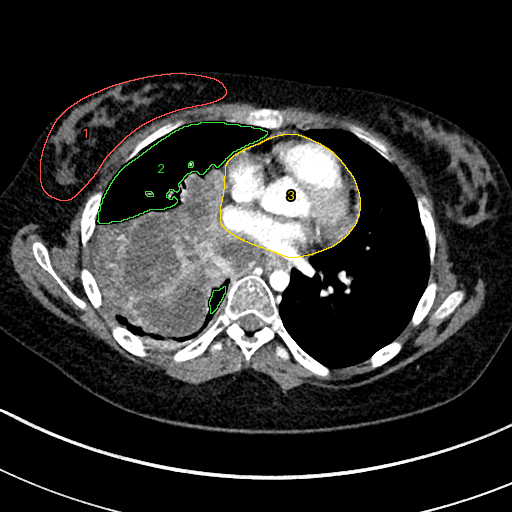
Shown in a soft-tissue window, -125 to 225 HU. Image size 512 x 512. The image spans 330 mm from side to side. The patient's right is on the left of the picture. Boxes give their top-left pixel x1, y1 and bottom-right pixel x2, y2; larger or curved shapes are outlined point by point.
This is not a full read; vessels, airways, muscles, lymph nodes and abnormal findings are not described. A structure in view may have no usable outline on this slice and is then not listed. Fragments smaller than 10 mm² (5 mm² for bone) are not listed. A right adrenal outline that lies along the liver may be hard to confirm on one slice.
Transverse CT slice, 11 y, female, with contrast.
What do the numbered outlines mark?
1: right breast
2: right lung
3: heart
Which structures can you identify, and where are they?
Vertebral canal: outline [248, 314, 257, 317, 261, 321, 261, 326, 256, 330, 249, 331, 241, 326, 241, 319, 243, 316]
Right lung: outline [200, 122, 251, 126, 265, 130, 267, 134, 234, 151, 218, 167, 212, 164, 203, 174, 196, 171, 188, 173, 178, 184, 177, 192, 170, 189, 166, 194, 170, 199, 173, 196, 177, 199, 174, 205, 150, 209, 121, 221, 97, 221, 102, 198, 125, 165, 175, 130]; outline [223, 286, 225, 286, 225, 293, 217, 308, 212, 313, 210, 313, 209, 301, 212, 292, 213, 290, 218, 290]
Left lung: outline [312, 130, 339, 130, 353, 135, 401, 175, 415, 199, 429, 258, 427, 283, 404, 328, 368, 358, 344, 367, 330, 367, 307, 353, 287, 331, 279, 309, 292, 271, 297, 270, 309, 278, 317, 275, 322, 278, 322, 272, 310, 262, 311, 257, 339, 244, 360, 218, 361, 197, 354, 175, 331, 148, 310, 135] with a hole [342, 269, 351, 279, 348, 285, 336, 276] with a hole [328, 285, 334, 288, 334, 292, 321, 298, 320, 290]
Heart: outline [282, 134, 304, 136, 332, 151, 353, 176, 360, 197, 357, 221, 344, 238, 331, 247, 298, 257, 287, 257, 244, 241, 227, 231, 220, 222, 227, 161, 245, 148]
Esophagus: x1=266 y1=256 x2=281 y2=270
Right breast: outline [170, 73, 214, 78, 223, 84, 226, 94, 210, 103, 167, 113, 137, 128, 106, 157, 94, 176, 71, 199, 59, 200, 43, 190, 40, 182, 42, 150, 54, 122, 68, 107, 115, 84]
Left breast: outline [379, 101, 401, 102, 426, 110, 469, 135, 493, 158, 505, 181, 507, 206, 503, 221, 492, 237, 475, 241, 448, 228, 424, 172, 365, 117, 367, 108]
Bone: outline [37, 242, 45, 248, 48, 255, 49, 263, 56, 276, 75, 297, 85, 304, 83, 307, 79, 306, 69, 296, 58, 281, 38, 262, 33, 250, 33, 245]; outline [97, 195, 99, 195, 100, 197, 99, 205, 93, 218, 93, 230, 87, 239, 83, 242, 81, 231, 82, 215, 88, 202]; outline [84, 270, 92, 276, 100, 293, 100, 303, 97, 306, 95, 306, 91, 302, 84, 288, 82, 280, 82, 273]; outline [119, 327, 127, 330, 140, 340, 143, 347, 142, 350, 145, 354, 144, 355, 136, 355, 128, 351, 117, 341, 114, 337, 113, 332, 115, 329]; outline [178, 122, 179, 125, 157, 137, 132, 155, 138, 145, 149, 136, 164, 127, 168, 123, 175, 124]; outline [249, 276, 257, 276, 264, 282, 274, 300, 276, 317, 280, 320, 281, 325, 307, 355, 327, 370, 324, 375, 315, 373, 302, 365, 295, 358, 283, 338, 273, 328, 273, 321, 267, 322, 252, 311, 235, 319, 229, 318, 229, 322, 212, 338, 201, 353, 181, 361, 174, 358, 180, 350, 202, 336, 220, 316, 226, 313, 230, 290, 236, 282]; x1=214 y1=344 x2=220 y2=348; outline [234, 323, 237, 324, 243, 331, 241, 339, 244, 341, 250, 343, 256, 342, 258, 339, 255, 336, 256, 332, 260, 331, 265, 327, 269, 328, 273, 332, 273, 336, 258, 347, 249, 357, 249, 359, 246, 359, 245, 354, 240, 346, 227, 332, 228, 328]; outline [259, 110, 276, 111, 281, 117, 281, 124, 278, 127, 267, 127, 256, 124, 254, 122, 255, 120, 253, 112]; x1=278 y1=349 x2=286 y2=357; outline [352, 125, 368, 131, 372, 135, 374, 141, 387, 149, 388, 157, 383, 156, 351, 131, 350, 126]; outline [393, 343, 399, 345, 399, 350, 396, 354, 382, 364, 375, 366, 372, 361, 372, 357, 374, 354, 382, 348]; outline [432, 284, 435, 286, 432, 304, 424, 317, 418, 323, 414, 323, 413, 317, 418, 303, 427, 288]; outline [419, 202, 421, 203, 421, 206, 429, 213, 433, 222, 435, 233, 435, 246, 432, 257, 429, 237, 427, 235, 427, 232, 421, 219]; outline [458, 291, 462, 293, 462, 296, 457, 304, 445, 316, 439, 317, 437, 314, 439, 308, 449, 296, 454, 292]
Body surface (skin): outline [188, 70, 254, 74, 388, 94, 447, 118, 492, 153, 511, 185, 511, 331, 468, 389, 435, 409, 366, 427, 294, 435, 204, 431, 144, 419, 107, 403, 1, 332, 0, 193, 13, 179, 40, 134, 63, 110, 96, 90, 137, 76]